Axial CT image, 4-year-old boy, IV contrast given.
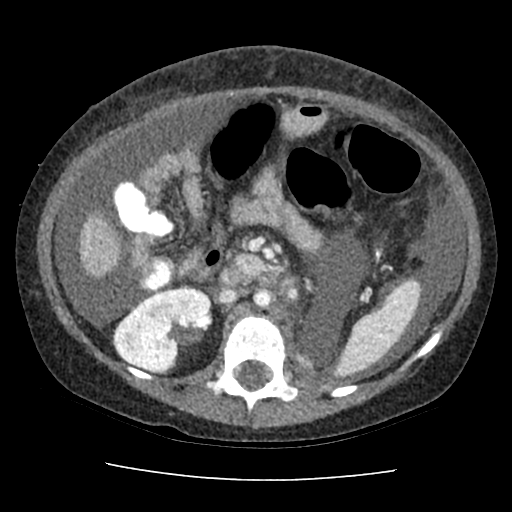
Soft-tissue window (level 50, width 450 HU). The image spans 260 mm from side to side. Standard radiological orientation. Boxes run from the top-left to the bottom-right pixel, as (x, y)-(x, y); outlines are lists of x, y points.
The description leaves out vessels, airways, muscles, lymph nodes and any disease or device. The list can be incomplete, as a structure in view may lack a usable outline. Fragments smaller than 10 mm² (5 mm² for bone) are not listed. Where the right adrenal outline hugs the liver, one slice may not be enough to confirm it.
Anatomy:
| Organ or tissue | Where |
|---|---|
| Liver | (79, 209)-(121, 279) |
| Small intestine | outline (182, 146) (192, 148) (201, 165) (207, 241) (182, 279) (153, 291) (144, 291) (135, 284) (127, 270) (130, 236) (116, 215) (114, 187) (122, 180) (133, 181) (141, 170) (165, 151); outline (269, 159) (277, 166) (285, 198) (318, 228) (328, 241) (321, 254) (314, 259) (304, 260) (272, 227) (255, 224) (234, 228) (226, 217) (230, 197) (244, 187); (279, 102)-(329, 141) |
| Right kidney | outline (175, 288) (194, 288) (204, 292) (210, 301) (208, 311) (187, 325) (175, 323) (170, 328) (168, 335) (176, 342) (177, 360) (168, 371) (155, 373) (129, 363) (114, 345) (116, 327) (146, 298) |
| Large intestine | outline (257, 97) (267, 98) (277, 105) (277, 126) (264, 157) (247, 174) (227, 187) (221, 213) (226, 236) (225, 252) (213, 279) (207, 283) (190, 281) (190, 273) (208, 248) (217, 194) (206, 168) (206, 147) (232, 110); outline (349, 120) (370, 122) (405, 139) (420, 152) (423, 168) (414, 185) (405, 193) (381, 195) (366, 188) (348, 164) (344, 152) (338, 152) (335, 157) (351, 180) (355, 199) (349, 215) (338, 223) (331, 223) (305, 213) (294, 203) (282, 180) (282, 161) (286, 151) (296, 145) (329, 152) (333, 128) |
| Duodenum | (218, 265)-(287, 297) |
| Pancreas | (232, 252)-(266, 276); (294, 352)-(315, 376) |
| Spinal canal | (241, 366)-(263, 385) |
| Spleen | outline (407, 279) (417, 280) (421, 291) (415, 312) (400, 338) (384, 355) (363, 370) (346, 377) (336, 377) (334, 370) (353, 325) (360, 318) (378, 310) (388, 294) |
| Bones | (129, 368)-(150, 378); outline (250, 316) (266, 319) (277, 328) (283, 344) (282, 373) (286, 384) (297, 390) (292, 399) (284, 400) (277, 396) (258, 398) (249, 408) (243, 396) (229, 394) (223, 388) (216, 392) (208, 385) (208, 383) (217, 382) (219, 375) (224, 371) (224, 349) (232, 330) (238, 322) with a hole (249, 358) (264, 362) (273, 372) (273, 377) (269, 382) (252, 392) (245, 390) (232, 374) (232, 370) (240, 362); (332, 386)-(356, 396); (418, 333)-(439, 356) |
| Skin surface | outline (260, 45) (292, 47) (332, 56) (375, 72) (415, 95) (450, 127) (469, 152) (485, 184) (493, 216) (497, 258) (491, 298) (473, 349) (454, 382) (438, 398) (418, 409) (365, 429) (324, 439) (284, 443) (201, 439) (128, 419) (78, 397) (61, 385) (44, 363) (30, 332) (17, 282) (16, 233) (24, 198) (48, 152) (85, 111) (128, 83) (164, 66) (216, 50) |